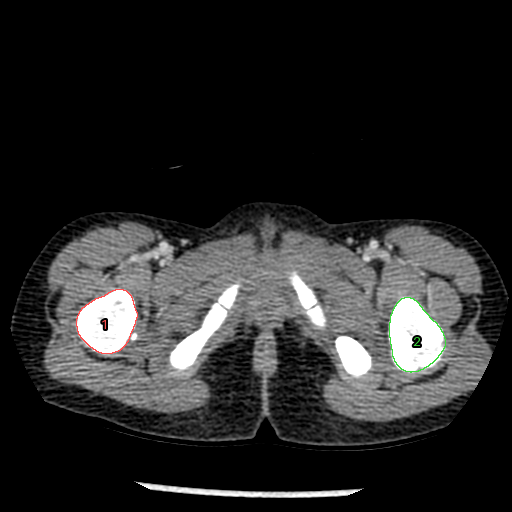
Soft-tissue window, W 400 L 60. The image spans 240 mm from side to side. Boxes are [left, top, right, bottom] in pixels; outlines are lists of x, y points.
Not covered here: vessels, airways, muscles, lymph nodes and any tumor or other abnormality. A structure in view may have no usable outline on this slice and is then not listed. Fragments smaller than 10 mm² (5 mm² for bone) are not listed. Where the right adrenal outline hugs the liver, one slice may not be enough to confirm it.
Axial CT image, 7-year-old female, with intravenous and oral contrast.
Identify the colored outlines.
1: upper right femur
2: upper left femur
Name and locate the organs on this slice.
- Upper right femur: outline 115,289 126,290 131,295 137,317 126,344 118,351 101,353 90,347 80,337 77,331 76,318 81,308 86,304; area 6.5 cm²
- Upper left femur: outline 404,297 416,300 437,323 445,338 445,346 438,357 423,369 411,372 401,369 394,361 389,337 390,315 396,303; area 6.8 cm²
- Remaining bones: outline 235,284 238,287 231,306 225,309 226,315 224,319 207,339 193,363 184,369 174,367 171,364 170,356 176,346 202,326 212,306 228,288; outline 294,273 311,290 316,300 312,307 313,308 319,306 325,320 322,326 319,326 312,321 306,313 307,310 301,304 298,298 298,294 292,284 291,277; outline 340,336 347,336 355,340 367,352 371,360 371,365 365,373 356,377 347,372 344,368 335,344 336,339
- Body surface (skin): outline 253,202 293,204 340,222 382,218 434,220 455,226 479,242 505,284 508,302 493,349 477,383 446,424 411,439 352,449 291,443 268,432 231,442 195,442 138,433 102,420 66,413 46,400 21,356 12,317 28,270 56,232 80,217 112,211 206,224